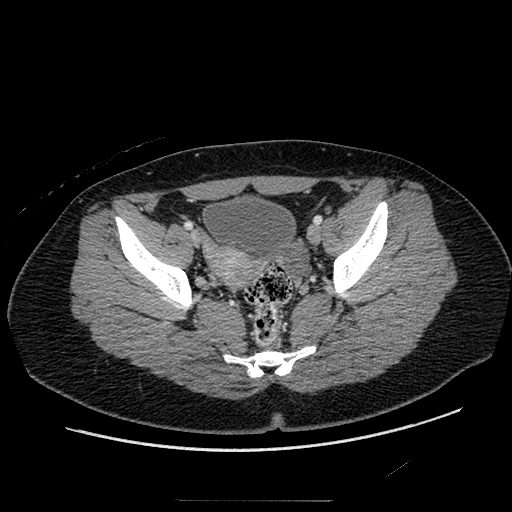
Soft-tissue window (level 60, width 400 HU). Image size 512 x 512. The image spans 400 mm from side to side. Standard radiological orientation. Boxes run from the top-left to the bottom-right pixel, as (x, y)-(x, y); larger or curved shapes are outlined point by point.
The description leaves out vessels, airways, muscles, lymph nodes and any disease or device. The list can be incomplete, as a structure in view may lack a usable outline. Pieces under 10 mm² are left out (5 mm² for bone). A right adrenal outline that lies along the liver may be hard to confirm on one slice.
CT, axial slice, girl aged 16, with intravenous and oral contrast.
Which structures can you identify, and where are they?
- Large intestine: (243, 265)-(292, 305)
- Urinary bladder: outline (243, 196) (279, 204) (291, 213) (295, 230) (292, 239) (285, 246) (270, 253) (255, 253) (237, 245) (221, 243) (211, 235) (203, 220) (205, 207)
- Rectum: (253, 306)-(282, 349)
- Uterus and cervix: (208, 246)-(261, 287)
- Gonad (ovary): (282, 241)-(308, 279)
- Skeleton: outline (116, 217) (120, 217) (126, 223) (142, 245) (155, 258) (168, 265) (178, 267) (185, 273) (191, 291) (191, 303) (184, 305) (175, 301) (163, 293) (130, 263) (121, 247); outline (308, 346) (314, 346) (315, 351) (306, 356) (296, 359) (292, 364) (292, 367) (289, 372) (284, 375) (278, 375) (275, 373) (275, 371) (281, 365) (280, 363) (275, 365) (259, 365) (258, 367) (263, 373) (258, 377) (252, 377) (249, 375) (248, 368) (244, 364) (234, 361) (226, 361) (224, 358) (226, 354) (238, 358) (250, 358) (257, 353) (265, 351) (291, 353) (297, 352); outline (380, 202) (385, 202) (388, 212) (386, 220) (387, 234) (382, 248) (360, 278) (350, 287) (339, 292) (336, 290) (333, 280) (334, 261) (338, 256) (352, 247) (361, 237)
- Outer skin contour: outline (264, 140) (313, 140) (391, 154) (427, 170) (469, 200) (492, 228) (511, 261) (509, 296) (489, 356) (435, 393) (411, 405) (360, 423) (307, 433) (270, 431) (261, 435) (222, 437) (153, 429) (101, 415) (38, 384) (18, 349) (8, 317) (8, 303) (24, 263) (74, 198) (96, 182) (169, 154) (204, 146)